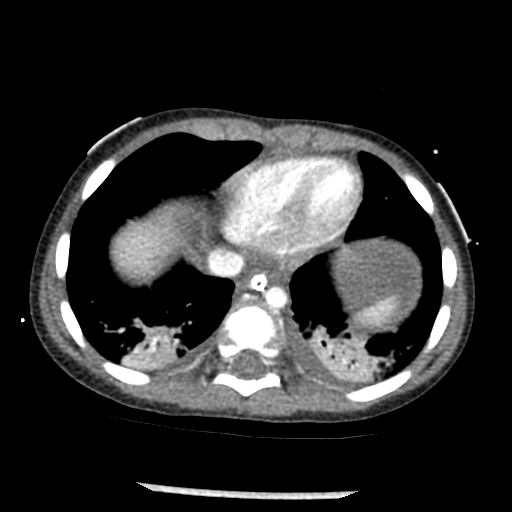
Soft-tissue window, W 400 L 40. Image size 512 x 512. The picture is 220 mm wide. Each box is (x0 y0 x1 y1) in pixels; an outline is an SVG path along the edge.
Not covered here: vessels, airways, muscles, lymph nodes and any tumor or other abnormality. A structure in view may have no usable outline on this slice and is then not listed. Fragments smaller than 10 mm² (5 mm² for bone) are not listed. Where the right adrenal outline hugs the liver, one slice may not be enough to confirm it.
Transverse CT slice, boy, 3 years old, IV contrast given.
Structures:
| Structure | Location |
|---|---|
| Spinal canal | (233 350 260 376) |
| Right lung | outline M169 134H189L208 142H254L260 149L253 158L215 183L171 191L155 199L145 209L124 217L105 241L107 270L116 286L124 292L153 294L157 283L175 270L182 266L191 268L203 276L229 280L233 284L229 306L215 328L194 344L185 329L194 321L184 313L170 322L151 324L139 315H133L128 323L116 327L100 319L101 332L113 334L114 342L118 339L112 354L106 356L85 334L70 301L68 265L72 230L86 201L119 164L147 144Z; (122 329 136 340) |
| Left lung | (290 268 343 325); outline M362 152L379 159L394 172L433 225L439 246L441 294L427 332L418 334L406 328L420 305L425 289L424 265L415 248L389 233L348 237L350 226L364 200L366 184L358 159Z |
| Heart | outline M302 154L340 156L359 169L362 189L348 225L320 247L282 260L253 254L227 240L218 227L217 212L234 181L262 161Z |
| Esophagus | (244 267 271 294) |
| Liver | outline M176 202H191L199 208L193 233L187 244L151 280L137 283L125 278L115 267L112 258L111 245L116 235L126 225L140 220L157 207Z |
| Spleen | outline M392 294H398L400 297V301L395 315L387 323L376 327H365L352 318L351 316L354 313Z |
| Bones | (55 234 69 276); (61 302 84 346); (82 160 113 198); outline M106 363L114 364L117 366L140 372L148 378V381L143 384H130L124 382L106 370L104 367Z; outline M222 373L229 374L238 379L243 380H258L265 377L268 374H274L279 378V384L276 386L274 385L262 387L248 395H243L228 385L214 382L216 377Z; (219 306 277 357); outline M406 371H408L410 375L402 384L392 391L379 397L367 401H356L349 398L347 395L368 386H372L388 380Z; (405 176 433 212); (428 306 449 348); (442 248 456 286) |
| Skin surface | outline M182 108H215L265 117L360 124L401 147L435 179L449 197L465 230L474 280L473 318L467 340L455 362L438 382L411 402L370 419L328 424L261 423L175 417L133 409L88 389L54 361L42 345L32 322L29 285L38 241L58 197L87 153L108 133L137 118Z |